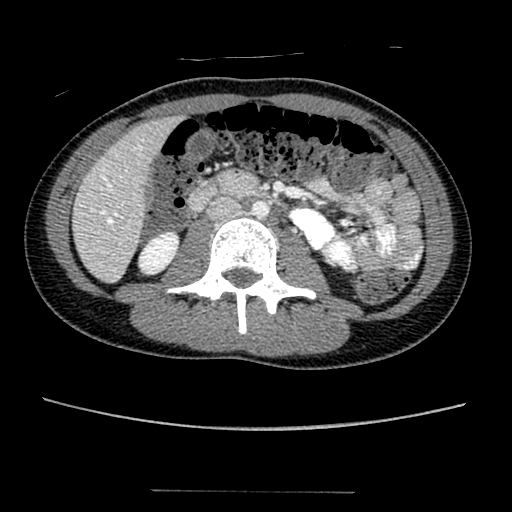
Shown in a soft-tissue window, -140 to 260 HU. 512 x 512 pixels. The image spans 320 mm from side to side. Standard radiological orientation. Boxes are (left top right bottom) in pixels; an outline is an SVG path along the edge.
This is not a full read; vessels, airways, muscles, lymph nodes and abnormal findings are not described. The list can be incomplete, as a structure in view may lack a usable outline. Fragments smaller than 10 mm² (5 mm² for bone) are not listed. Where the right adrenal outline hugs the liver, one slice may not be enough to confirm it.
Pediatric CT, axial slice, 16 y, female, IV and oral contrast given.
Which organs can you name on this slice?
Liver, gallbladder, duodenum, small intestine, large intestine and right kidney.
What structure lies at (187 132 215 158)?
Gallbladder.
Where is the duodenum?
Outline M229 168L242 169L251 172L258 179L256 187L260 191L282 202L286 208L283 210L271 199L266 197L256 196L244 199L219 190L211 197L202 210L198 212L190 211L187 206L189 194L203 186L218 173Z.
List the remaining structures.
- Liver: outline M180 114L185 117L149 163L141 230L129 262L117 280L103 281L86 268L76 248L72 207L77 191L96 162L131 129L150 120Z
- Small intestine: outline M320 172L326 174L331 187L343 196L362 194L378 179L388 181L395 174L406 176L408 187L415 193L421 208L419 218L424 244L418 265L414 269L386 266L347 270L337 267L316 250L290 220L292 208L301 205L320 212L344 236H361L372 225L368 219L341 209L306 186L305 182Z
- Large intestine: outline M245 101L354 122L391 151L395 170L388 176L373 178L357 193H342L330 182L328 168L324 164L315 172L295 180L266 177L242 166L228 147L207 158L201 182L187 192L188 223L181 229L156 233L142 243L148 174L170 134L185 120Z; (352 268 411 304)
- Right kidney: (138 232 178 275)
- Bones: outline M239 218L256 222L269 232L275 242V270L279 278L290 286L306 288L315 294L313 297H283L277 302L273 313L268 311L262 298L247 295L246 327L243 333L239 331L237 299L233 292L225 291L218 298L212 299L192 291H171L199 280L206 273L212 241L218 229Z with a hole M235 265L250 267L261 273L262 277L247 288H237L221 274Z
- Skin surface: outline M198 76L294 77L338 84L386 106L432 146L459 190L471 232V259L465 285L450 313L432 333L410 349L374 363L337 369H287L238 359H176L122 349L81 333L45 303L28 270L24 226L30 199L48 165L78 132L104 113L164 84Z